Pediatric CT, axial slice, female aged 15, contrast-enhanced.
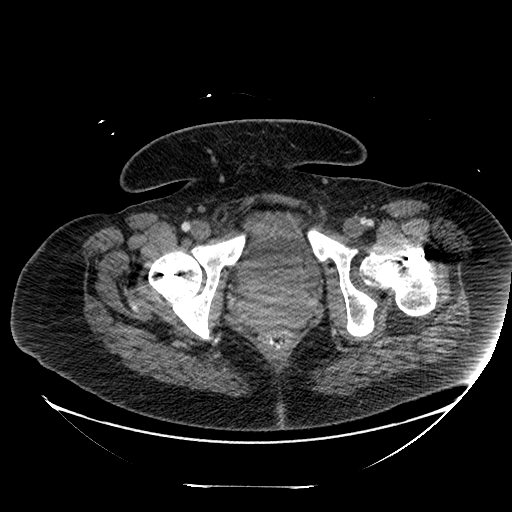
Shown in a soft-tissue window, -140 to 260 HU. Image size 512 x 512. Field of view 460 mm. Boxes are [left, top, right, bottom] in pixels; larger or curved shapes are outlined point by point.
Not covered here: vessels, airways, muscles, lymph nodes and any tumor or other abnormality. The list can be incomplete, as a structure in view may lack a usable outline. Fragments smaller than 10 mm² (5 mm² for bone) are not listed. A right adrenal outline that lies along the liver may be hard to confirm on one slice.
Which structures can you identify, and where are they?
| Structure | Location |
|---|---|
| Right femoral head | [147, 251, 201, 304] |
| Rectum | [260, 333, 294, 351] |
| Left proximal femur | outline 373,252 397,254 420,265 434,284 436,291 434,307 424,314 410,315 397,305 395,292 391,287 373,287 367,284 360,276 358,269 367,256 |
| Other bones | outline 238,236 244,237 242,251 233,264 226,264 220,270 218,285 208,313 209,336 207,339 203,338 191,330 172,307 190,300 196,294 200,294 206,284 206,271 194,258 192,250 199,246 217,244; outline 312,230 333,239 351,250 356,250 349,264 348,276 350,282 357,290 366,294 376,303 373,315 374,326 368,334 355,336 348,331 346,327 346,302 340,288 340,275 337,265 331,257 323,261 314,253 308,237 308,233; [397, 250, 411, 258] |
| Skin surface | outline 248,118 320,122 347,132 365,148 365,158 356,165 315,166 314,169 322,174 368,178 397,186 421,182 445,184 471,195 496,217 511,236 511,288 492,355 466,390 431,395 336,429 279,433 292,434 288,435 223,435 175,427 119,409 45,368 17,345 11,329 11,303 18,277 29,258 56,229 81,216 115,212 149,196 168,192 170,188 163,187 151,193 136,194 125,190 120,183 127,161 154,139 189,126 |